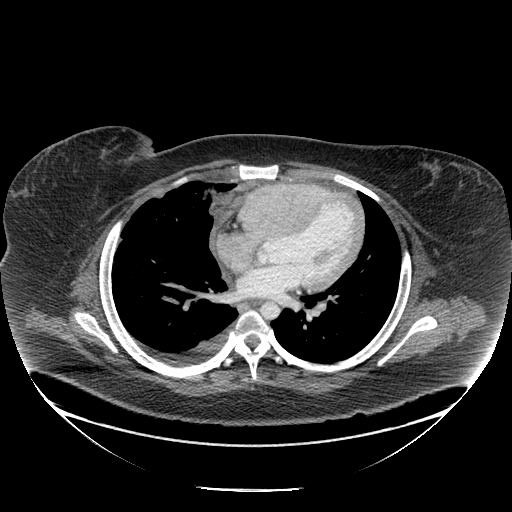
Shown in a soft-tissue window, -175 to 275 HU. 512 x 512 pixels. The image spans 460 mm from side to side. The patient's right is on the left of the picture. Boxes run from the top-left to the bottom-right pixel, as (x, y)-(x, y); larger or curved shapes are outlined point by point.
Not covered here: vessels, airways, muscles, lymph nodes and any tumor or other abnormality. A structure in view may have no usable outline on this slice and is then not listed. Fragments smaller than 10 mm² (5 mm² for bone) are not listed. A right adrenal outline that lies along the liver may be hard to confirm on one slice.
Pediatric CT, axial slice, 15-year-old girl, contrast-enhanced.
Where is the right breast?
Outline (105, 126) (125, 127) (143, 134) (170, 171) (147, 181) (72, 259) (55, 265) (36, 265) (13, 255) (4, 239) (3, 208) (17, 173) (34, 154) (57, 140) (81, 130).
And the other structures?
- Right lung: outline (188, 182) (208, 185) (202, 194) (202, 199) (209, 203) (208, 213) (212, 217) (208, 249) (226, 288) (215, 291) (209, 287) (202, 291) (173, 281) (161, 281) (162, 286) (191, 296) (181, 303) (169, 295) (160, 298) (181, 306) (185, 312) (192, 302) (203, 299) (234, 308) (237, 315) (222, 330) (201, 339) (193, 347) (163, 351) (143, 343) (125, 327) (113, 295) (113, 265) (123, 240) (121, 234) (131, 216) (150, 199) (160, 199); (216, 184)-(229, 191)
- Heart: outline (284, 181) (310, 181) (354, 195) (363, 211) (363, 235) (359, 249) (348, 268) (322, 290) (279, 300) (242, 293) (231, 283) (216, 254) (213, 244) (215, 230) (227, 206) (239, 195) (261, 184)
- Spinal canal: outline (248, 335) (257, 336) (261, 341) (260, 343) (253, 348) (249, 347) (244, 342) (244, 338)
- Left lung: outline (361, 194) (371, 198) (384, 211) (398, 238) (400, 270) (394, 301) (374, 336) (350, 356) (328, 363) (297, 357) (279, 343) (271, 323) (284, 310) (302, 313) (310, 323) (326, 311) (330, 302) (339, 303) (337, 298) (341, 295) (327, 291) (358, 259) (363, 248) (367, 219) with a hole (303, 323) (309, 327) (307, 330) (302, 329)
- Left breast: outline (335, 143) (428, 148) (466, 158) (493, 174) (504, 192) (510, 222) (511, 271) (508, 284) (494, 288) (474, 275) (397, 197) (327, 155)
- Bones: outline (77, 312) (86, 313) (93, 317) (99, 328) (108, 336) (116, 351) (113, 351) (98, 336) (88, 332) (82, 327) (76, 320) (75, 314); outline (119, 222) (110, 270) (110, 288) (116, 313) (126, 332) (144, 353) (173, 368) (199, 365) (209, 360) (222, 349) (232, 331) (237, 335) (258, 330) (261, 326) (251, 315) (237, 328) (241, 316) (249, 311) (256, 312) (280, 346) (300, 360) (320, 365) (348, 360) (365, 348) (387, 322) (397, 300) (401, 270) (407, 253) (412, 261) (408, 297) (398, 322) (383, 344) (364, 360) (332, 373) (291, 364) (271, 344) (256, 363) (255, 379) (245, 357) (234, 348) (226, 356) (231, 360) (229, 363) (223, 360) (218, 366) (193, 376) (165, 375) (143, 365) (123, 347) (104, 311) (99, 281) (101, 255) (110, 231) with a hole (250, 333) (260, 338) (255, 349) (258, 353) (254, 355) (244, 343); (177, 178)-(185, 183); outline (241, 165) (259, 168) (266, 168) (275, 165) (277, 166) (277, 171) (275, 173) (276, 176) (273, 179) (264, 177) (243, 179) (240, 176) (239, 167); outline (337, 174) (367, 188) (373, 192) (378, 197) (378, 199) (375, 199) (359, 189) (355, 189) (337, 181) (334, 178); outline (425, 316) (432, 317) (436, 321) (437, 325) (430, 330) (417, 331) (413, 333) (395, 353) (382, 364) (379, 365) (379, 361) (405, 337) (412, 325) (417, 320)
- Skin surface: outline (103, 126) (138, 130) (160, 150) (221, 134) (282, 134) (347, 144) (418, 146) (457, 154) (478, 163) (499, 182) (507, 199) (511, 225) (511, 287) (489, 361) (477, 379) (457, 395) (446, 412) (435, 421) (423, 420) (389, 432) (323, 444) (276, 448) (201, 446) (136, 436) (65, 416) (55, 407) (47, 389) (26, 368) (11, 330) (2, 296) (0, 272) (0, 259) (6, 244) (2, 208) (12, 181) (34, 153) (68, 134)